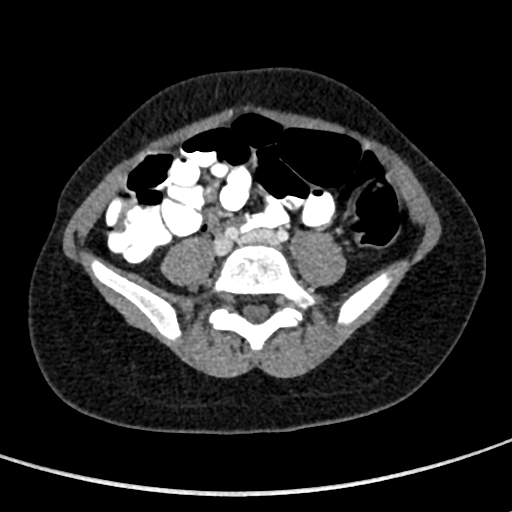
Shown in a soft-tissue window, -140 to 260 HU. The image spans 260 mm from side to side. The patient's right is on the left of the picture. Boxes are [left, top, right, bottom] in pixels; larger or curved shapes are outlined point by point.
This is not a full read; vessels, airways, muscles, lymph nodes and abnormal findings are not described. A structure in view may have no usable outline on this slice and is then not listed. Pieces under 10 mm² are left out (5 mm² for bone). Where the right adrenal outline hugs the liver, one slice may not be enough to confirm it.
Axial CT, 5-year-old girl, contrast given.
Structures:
[{"structure": "large intestine", "location": ["outline 121,188 132,192 162,188 164,194 160,208 161,217 175,237 164,247 156,249 149,259 134,265 120,260 105,246 106,212 112,198", "[199, 221, 209, 233]", "outline 293,125 343,132 378,155 395,180 403,201 402,228 390,246 380,250 357,247 351,230 350,188 325,189 312,185 285,162 278,152 278,139 287,127"]},
{"structure": "small intestine", "location": ["outline 243,111 269,114 284,122 275,140 276,154 302,182 332,196 336,214 331,224 323,228 309,227 295,210 289,214 289,222 281,227 256,227 241,232 243,220 236,212 208,206 193,232 178,235 164,217 167,189 163,185 142,189 130,189 124,185 125,173 147,150 174,148 191,133 225,124"]},
{"structure": "bones", "location": ["outline 96,262 165,301 175,314 179,329 178,335 174,338 169,338 161,333 152,321 132,301 102,282 93,270 93,264", "outline 286,308 292,308 299,313 300,318 298,321 293,325 283,326 273,331 259,348 252,347 242,335 233,330 216,328 211,321 211,315 216,310 225,310 240,316 251,324 257,325 265,322 273,315", "outline 247,246 263,246 279,252 284,258 291,276 311,297 311,301 302,305 280,293 236,293 219,289 217,282 226,261 233,252", "outline 380,276 384,276 387,279 387,283 377,297 353,320 345,323 342,322 340,320 340,312 344,304 354,294"]},
{"structure": "skin surface", "location": ["outline 269,66 313,70 353,88 381,110 461,193 477,221 485,248 483,287 463,334 440,368 410,397 379,413 342,423 282,433 153,434 117,427 77,411 62,401 45,381 32,351 27,327 30,275 64,186 84,159 129,114 166,86 207,72"]}]